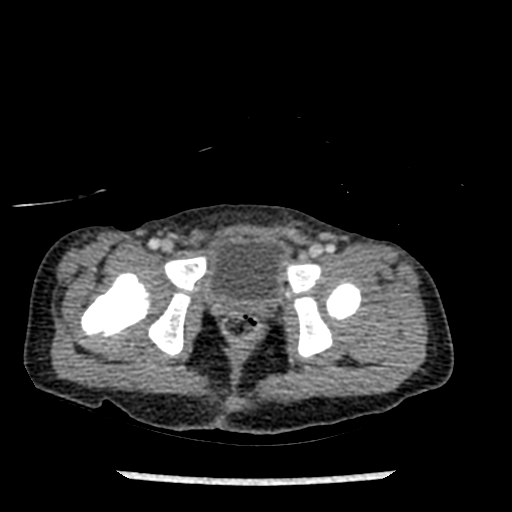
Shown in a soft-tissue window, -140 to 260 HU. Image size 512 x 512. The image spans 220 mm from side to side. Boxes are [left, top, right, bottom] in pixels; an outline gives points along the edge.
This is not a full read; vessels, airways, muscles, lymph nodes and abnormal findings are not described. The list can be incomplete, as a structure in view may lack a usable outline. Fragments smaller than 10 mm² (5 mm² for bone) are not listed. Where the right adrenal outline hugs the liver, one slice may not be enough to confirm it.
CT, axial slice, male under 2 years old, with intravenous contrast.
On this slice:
Right proximal femur: outline 128,272 134,273 145,289 148,300 147,315 137,323 106,337 100,333 84,333 80,325 83,313 100,295 111,287 120,274. Urinary bladder at outline 233,237 273,237 287,245 282,296 277,303 234,306 217,303 206,297 205,287 212,251 220,241. The rectum is at outline 233,310 240,310 252,314 260,322 260,328 255,339 248,348 241,352 234,351 228,346 218,325 220,319 227,312. Left proximal femur at outline 343,283 348,283 359,290 360,301 353,313 346,317 337,319 329,313 327,309 327,301 334,289 338,285. The other bones are at outline 178,293 181,293 187,297 189,302 183,322 182,348 178,353 171,355 163,351 148,334 149,328 164,314 174,295; outline 199,258 203,260 204,269 197,279 198,280 194,284 198,287 196,289 188,290 177,286 168,277 165,271 165,265 169,262 175,260 194,260; outline 304,264 318,266 320,269 319,277 310,288 305,291 300,291 296,293 293,290 288,279 288,268 291,265; outline 303,297 310,297 316,303 319,316 329,330 332,341 331,344 325,349 307,357 301,355 298,351 300,324 298,313 294,306 296,299. Skin surface at outline 218,204 290,208 340,228 390,242 410,254 431,277 445,311 453,348 452,366 447,378 434,389 381,413 275,436 161,429 113,408 79,407 41,390 26,365 24,341 32,285 48,250 63,236 81,228 132,227 181,211.